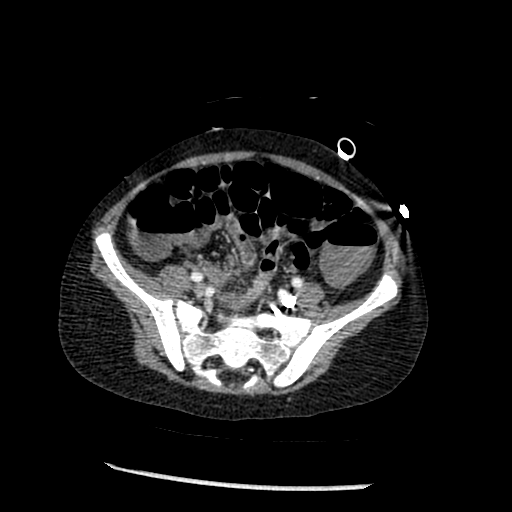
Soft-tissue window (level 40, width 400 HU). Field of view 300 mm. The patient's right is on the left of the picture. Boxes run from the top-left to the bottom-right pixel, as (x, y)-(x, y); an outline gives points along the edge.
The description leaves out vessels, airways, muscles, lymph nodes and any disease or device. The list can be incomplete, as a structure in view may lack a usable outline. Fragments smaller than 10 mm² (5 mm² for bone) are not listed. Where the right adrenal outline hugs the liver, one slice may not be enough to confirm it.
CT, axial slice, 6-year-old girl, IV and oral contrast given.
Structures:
| Structure | Location |
|---|---|
| Small intestine | outline (246, 159) (284, 166) (268, 180) (266, 195) (271, 206) (287, 217) (300, 220) (318, 218) (326, 206) (326, 184) (347, 194) (367, 217) (339, 223) (328, 231) (319, 242) (313, 264) (307, 271) (297, 272) (292, 268) (291, 246) (295, 240) (290, 238) (277, 256) (276, 276) (265, 294) (248, 307) (235, 310) (217, 301) (216, 294) (220, 291) (244, 292) (253, 284) (265, 245) (274, 232) (253, 241) (258, 257) (251, 270) (230, 278) (223, 286) (216, 286) (199, 263) (207, 260) (229, 270) (235, 268) (241, 261) (235, 243) (228, 233) (211, 229) (198, 216) (192, 199) (175, 198) (167, 188) (163, 174) (176, 167) (233, 165); 42.3 cm² |
| Large intestine | outline (154, 183) (162, 184) (174, 200) (191, 202) (195, 217) (209, 231) (209, 237) (202, 245) (176, 247) (158, 261) (149, 261) (134, 250) (126, 236) (126, 206) (138, 191); (183, 260)-(199, 271); (269, 171)-(323, 218); outline (348, 223) (373, 224) (378, 235) (378, 246) (367, 269) (346, 286) (335, 289) (328, 285) (320, 275) (318, 268) (319, 251) (324, 241) (336, 228); 32.9 cm² |
| Bones | outline (104, 233) (109, 235) (115, 254) (127, 275) (147, 294) (162, 301) (168, 299) (172, 301) (172, 313) (180, 336) (180, 351) (184, 364) (181, 370) (177, 369) (167, 356) (151, 310) (142, 299) (115, 276) (106, 263) (96, 243) (96, 238); outline (179, 301) (201, 311) (202, 315) (196, 325) (203, 333) (221, 332) (228, 328) (234, 319) (254, 320) (261, 314) (302, 318) (309, 320) (310, 326) (295, 345) (286, 347) (289, 355) (271, 374) (268, 374) (256, 357) (248, 358) (238, 367) (232, 367) (219, 353) (206, 356) (201, 360) (199, 369) (203, 372) (214, 370) (215, 377) (220, 382) (217, 385) (198, 373) (194, 369) (196, 365) (185, 355) (182, 342) (189, 332) (182, 329) (176, 314) with a hole (254, 325) (274, 327) (282, 334) (281, 340) (260, 340) (250, 329); (244, 376)-(257, 387); outline (385, 275) (389, 276) (396, 285) (396, 293) (393, 297) (350, 320) (333, 333) (316, 352) (305, 370) (294, 381) (282, 386) (274, 382) (276, 377) (287, 367) (297, 347) (317, 325) (339, 319) (358, 308) (372, 294) |
| Skin surface | outline (213, 128) (275, 130) (329, 146) (342, 160) (359, 168) (399, 217) (419, 259) (427, 300) (427, 328) (411, 370) (388, 393) (366, 403) (305, 417) (226, 421) (123, 397) (89, 381) (68, 360) (58, 333) (60, 286) (68, 254) (84, 221) (109, 192) (147, 160) |